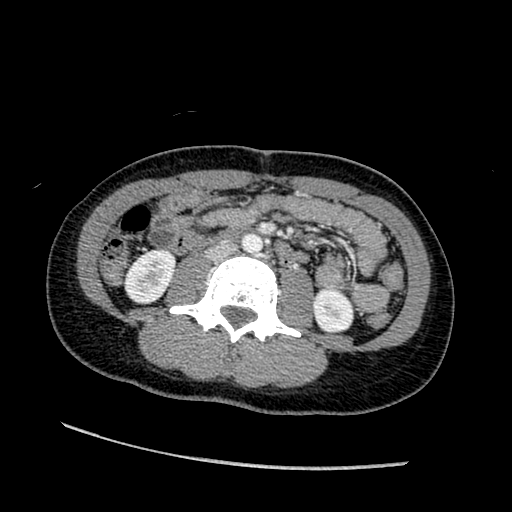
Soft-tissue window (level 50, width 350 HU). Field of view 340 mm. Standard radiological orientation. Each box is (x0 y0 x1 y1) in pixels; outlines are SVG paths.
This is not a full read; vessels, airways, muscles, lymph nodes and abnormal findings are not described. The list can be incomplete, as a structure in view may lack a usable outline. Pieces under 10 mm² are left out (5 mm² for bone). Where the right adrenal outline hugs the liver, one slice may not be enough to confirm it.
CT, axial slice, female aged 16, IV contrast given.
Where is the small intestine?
Outline M266 194L323 198L345 204L363 213L386 234L389 253L367 277L359 271L356 248L347 231L298 220L282 211L267 212L243 231L181 257L148 241L151 221L157 214H188L202 202L217 196H226L237 206L244 207Z; outline M275 239L284 240L297 252L309 254L310 262L307 263L295 261L286 264H281L278 261L272 246V242Z; outline M324 252L336 254L343 260L345 278L348 282L354 284H381L389 294L386 305L377 311L362 312L358 309L351 296L346 291L316 283V270L323 261Z; about 46.3 cm² on this slice.
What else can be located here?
Large intestine: outline M139 203L146 204L150 209L151 219L149 225L134 246V254L125 269L122 284L119 287L109 286L103 281L99 270V257L103 243L117 220L127 210Z; outline M192 190H201L209 193L210 195L197 204L180 211L161 212L156 211L154 209L157 202L162 197L174 193Z; outline M383 311L389 312L392 318L383 327L376 330L367 323L366 319L368 316L372 314Z; outline M392 261L397 262L404 271L403 285L398 291L389 290L384 285L378 274L382 266Z; about 18.8 cm² on this slice
Right kidney: outline M155 250H163L172 254L175 259L173 274L166 289L159 297L150 302L139 303L134 301L126 292L125 276L140 256Z; about 8.9 cm² on this slice
Left kidney: outline M323 288H332L340 291L350 302L353 308V317L350 325L346 329L341 331L327 332L319 326L314 315L313 305L317 293Z; about 6.4 cm² on this slice
Skeleton: outline M231 258L256 260L273 272L278 290L277 317L283 324L298 331L299 337L275 332L266 335L262 341L250 330L233 342L229 332L221 324L204 330L192 315L170 312L173 306L197 303L204 296L207 283L218 266Z with a hole M226 304L250 307L257 313V319L235 331L220 313V307Z
Outer skin contour: outline M211 144L340 156L381 172L411 197L441 245L451 273L454 297L453 324L447 349L436 372L420 390L398 403L362 415H266L213 401H185L156 395L95 372L62 344L48 312L46 270L52 243L67 214L105 178L136 160L175 148Z